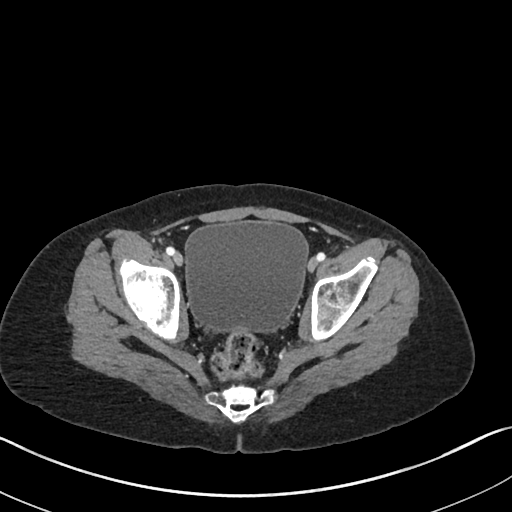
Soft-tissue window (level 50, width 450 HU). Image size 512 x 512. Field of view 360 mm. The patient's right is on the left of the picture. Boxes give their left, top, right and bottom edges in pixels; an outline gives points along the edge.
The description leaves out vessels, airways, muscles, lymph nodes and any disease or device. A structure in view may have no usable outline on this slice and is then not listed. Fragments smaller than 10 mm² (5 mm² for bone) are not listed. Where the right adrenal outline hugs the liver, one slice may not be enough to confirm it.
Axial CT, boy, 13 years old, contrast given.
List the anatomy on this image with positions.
Urinary bladder at outline (239, 221) (287, 224) (308, 243) (303, 287) (288, 318) (274, 331) (210, 328) (197, 319) (188, 299) (185, 246) (189, 236) (205, 226). The rectum is at left=209, top=331, right=264, bottom=381. Bones at outline (124, 260) (134, 260) (143, 265) (165, 268) (175, 277) (179, 288) (179, 315) (174, 337) (165, 338) (154, 332) (136, 315) (128, 303) (120, 273) (120, 267); outline (240, 386) (253, 389) (255, 393) (260, 397) (265, 391) (271, 391) (273, 399) (271, 402) (260, 406) (248, 414) (244, 419) (238, 421) (232, 420) (217, 406) (206, 401) (205, 396) (207, 394) (212, 392) (221, 394) (225, 390) (232, 387) with a hole (232, 403) (248, 403) (250, 406) (246, 410) (235, 412) (229, 408); outline (369, 257) (373, 258) (377, 269) (355, 309) (335, 332) (325, 338) (315, 339) (311, 331) (311, 298) (315, 285) (323, 278) (349, 271) (361, 260) (366, 260). Skin surface at outline (208, 184) (277, 184) (300, 188) (360, 208) (405, 234) (446, 279) (465, 316) (473, 341) (474, 362) (463, 388) (416, 419) (354, 441) (303, 451) (230, 454) (193, 447) (160, 447) (108, 435) (60, 421) (17, 397) (1, 381) (0, 319) (18, 282) (37, 254) (55, 237) (83, 222) (157, 194).